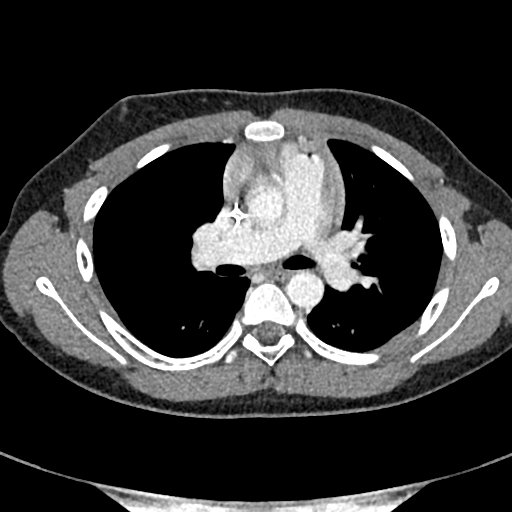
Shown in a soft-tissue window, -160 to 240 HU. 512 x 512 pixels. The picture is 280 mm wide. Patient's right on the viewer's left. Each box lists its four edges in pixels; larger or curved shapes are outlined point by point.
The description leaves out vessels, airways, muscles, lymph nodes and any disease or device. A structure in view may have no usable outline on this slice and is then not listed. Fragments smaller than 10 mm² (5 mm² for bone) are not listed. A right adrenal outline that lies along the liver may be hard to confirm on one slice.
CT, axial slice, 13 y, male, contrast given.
On this slice:
Right lung: outline (196, 144) (230, 144) (232, 151) (221, 174) (221, 206) (212, 219) (205, 219) (191, 232) (189, 263) (196, 272) (210, 272) (219, 278) (235, 276) (222, 275) (217, 271) (218, 267) (238, 266) (242, 271) (237, 276) (246, 278) (249, 284) (231, 322) (210, 347) (192, 355) (175, 357) (157, 351) (135, 335) (108, 298) (96, 270) (94, 225) (100, 209) (115, 188) (157, 158). Thymus: outline (292, 139) (322, 142) (333, 155) (341, 173) (344, 190) (344, 208) (341, 222) (338, 226) (335, 224) (337, 203) (335, 176) (327, 159) (312, 148) (283, 150) (268, 160) (257, 163) (248, 172) (234, 196) (230, 199) (224, 197) (224, 170) (229, 158) (242, 142) (277, 142). Spinal canal at outline (265, 321) (272, 321) (276, 323) (281, 329) (280, 336) (278, 340) (274, 343) (262, 343) (256, 337) (256, 327) (261, 322). Esophagus at left=265, top=266, right=291, bottom=281. Left lung: left=285, top=256, right=312, bottom=269; outline (333, 140) (348, 142) (370, 152) (405, 178) (431, 210) (441, 239) (437, 276) (421, 313) (381, 344) (363, 351) (327, 343) (308, 323) (309, 314) (321, 302) (328, 288) (346, 293) (356, 285) (366, 290) (375, 285) (380, 293) (382, 291) (380, 279) (376, 275) (366, 275) (360, 268) (362, 263) (359, 259) (368, 254) (368, 240) (374, 235) (362, 230) (364, 215) (360, 213) (351, 228) (342, 225) (346, 186) (340, 164) (329, 145). Bones: outline (40, 277) (45, 277) (50, 281) (56, 293) (72, 315) (92, 335) (119, 354) (125, 360) (125, 363) (120, 362) (109, 352) (93, 341) (75, 324) (58, 301) (39, 290) (36, 285) (36, 280); outline (79, 240) (81, 240) (85, 244) (91, 256) (92, 272) (88, 280) (85, 280) (83, 278) (77, 264) (76, 247); outline (101, 187) (104, 187) (107, 192) (105, 198) (95, 214) (92, 217) (85, 220) (84, 209) (86, 204) (92, 194); outline (100, 312) (104, 312) (131, 336) (154, 352) (176, 359) (190, 358) (207, 352) (216, 346) (232, 330) (235, 321) (239, 323) (241, 332) (226, 351) (214, 361) (191, 369) (164, 370) (149, 366) (127, 352) (108, 331); left=137, top=145, right=168, bottom=167; outline (263, 284) (272, 284) (283, 294) (294, 315) (293, 321) (290, 324) (286, 325) (270, 319) (264, 319) (254, 324) (245, 323) (242, 320) (245, 316) (245, 304) (250, 294); outline (248, 334) (255, 338) (262, 347) (277, 345) (282, 336) (286, 334) (290, 335) (293, 339) (293, 343) (270, 365) (264, 359) (258, 356) (250, 349) (248, 349) (243, 344) (244, 338); outline (264, 121) (275, 122) (279, 124) (283, 128) (283, 134) (280, 137) (270, 140) (256, 140) (247, 137) (247, 126) (254, 122); outline (300, 319) (302, 320) (308, 331) (325, 344) (346, 352) (359, 354) (374, 354) (377, 356) (377, 358) (374, 361) (366, 364) (348, 364) (330, 359) (320, 354) (297, 331) (296, 326); outline (374, 146) (381, 148) (395, 158) (409, 172) (412, 178) (410, 179) (376, 154) (373, 150); outline (492, 277) (495, 277) (498, 280) (498, 286) (496, 290) (491, 295) (483, 297) (476, 302) (455, 329) (432, 348) (414, 361) (412, 361) (411, 358) (414, 355) (441, 337) (458, 320) (481, 291) (486, 282); outline (445, 288) (447, 288) (448, 290) (448, 295) (442, 310) (428, 329) (420, 334) (419, 330) (422, 322) (422, 316) (426, 308) (434, 296); outline (442, 217) (447, 219) (453, 228) (455, 234) (456, 250) (455, 255) (452, 259) (446, 253) (442, 242) (442, 236) (440, 231) (440, 219). Skin surface at outline (188, 88) (264, 93) (300, 88) (347, 88) (389, 98) (428, 118) (478, 168) (510, 192) (510, 351) (450, 385) (392, 407) (342, 415) (250, 416) (243, 419) (182, 417) (119, 403) (79, 387) (35, 357) (0, 323) (1, 226) (8, 219) (20, 191) (45, 164) (119, 100) (137, 94).